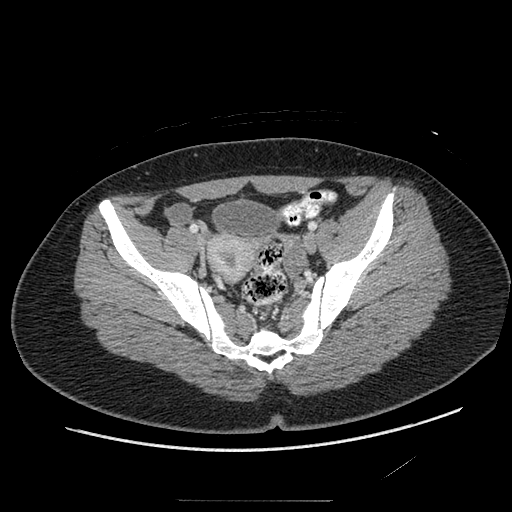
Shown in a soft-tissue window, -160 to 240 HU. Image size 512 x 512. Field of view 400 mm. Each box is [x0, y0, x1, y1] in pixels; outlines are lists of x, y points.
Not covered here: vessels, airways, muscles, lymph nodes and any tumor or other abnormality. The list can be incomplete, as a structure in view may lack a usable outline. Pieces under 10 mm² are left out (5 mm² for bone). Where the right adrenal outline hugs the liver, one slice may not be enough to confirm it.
CT, axial slice, female aged 16, with intravenous and oral contrast.
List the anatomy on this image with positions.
- Gonads: [167, 203, 191, 224]; [283, 242, 304, 279]
- Uterus with cervix: [206, 234, 255, 283]
- Bladder: [212, 200, 280, 235]
- Large bowel: [241, 236, 286, 306]; outline 322,189 332,191 337,196 335,201 328,205 322,206 319,212 312,218 304,220 297,225 289,226 278,208 284,204 301,198 306,192
- Bone: outline 390,193 393,195 393,222 388,242 360,274 348,302 321,331 322,338 311,353 290,351 292,358 270,372 251,366 242,358 230,358 214,351 212,335 208,339 183,319 160,288 120,255 99,208 101,202 109,200 134,247 154,269 182,273 196,282 199,289 202,287 212,301 224,333 235,345 245,347 252,336 262,330 282,339 300,334 315,283 321,277 324,279 335,263 348,261 360,253 with a hole 281,349 285,353 269,364 253,356 254,353 270,355
- Body surface (skin): outline 260,138 313,138 392,156 421,168 464,202 487,228 510,270 510,292 491,350 449,385 410,405 350,425 298,433 272,429 257,435 194,435 146,427 78,405 35,377 26,366 12,332 12,302 26,265 66,208 104,178 161,154 198,144